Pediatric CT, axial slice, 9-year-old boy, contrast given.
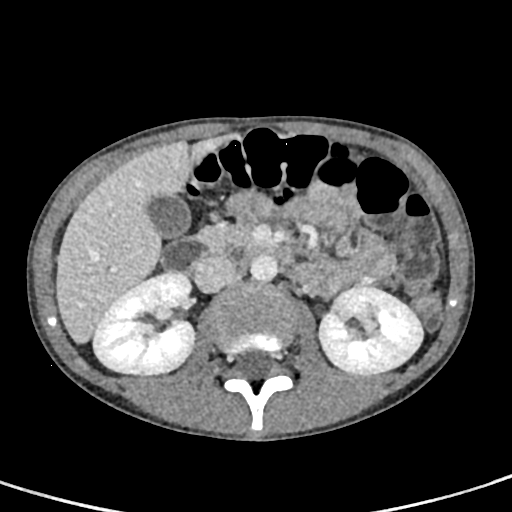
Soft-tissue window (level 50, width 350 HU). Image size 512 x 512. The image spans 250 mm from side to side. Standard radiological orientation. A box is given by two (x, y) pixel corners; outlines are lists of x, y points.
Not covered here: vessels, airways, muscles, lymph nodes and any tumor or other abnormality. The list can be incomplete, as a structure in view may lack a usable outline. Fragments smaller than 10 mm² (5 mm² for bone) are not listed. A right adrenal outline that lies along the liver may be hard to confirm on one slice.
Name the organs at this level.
Spinal canal, liver, gallbladder, pancreas, duodenum, small intestine, large intestine, right kidney and left kidney.
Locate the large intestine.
Outline (259, 125) (268, 126) (284, 136) (309, 133) (343, 142) (364, 156) (379, 156) (391, 161) (411, 180) (433, 210) (441, 234) (437, 248) (441, 255) (439, 293) (444, 318) (438, 329) (429, 333) (409, 305) (404, 286) (396, 273) (399, 264) (394, 243) (362, 220) (363, 211) (356, 201) (354, 177) (358, 163) (355, 160) (348, 157) (326, 158) (317, 166) (311, 185) (303, 191) (285, 184) (281, 190) (274, 191) (238, 188) (224, 182) (219, 187) (210, 187) (199, 199) (189, 199) (183, 194) (191, 171) (203, 157).
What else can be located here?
- Spinal canal: outline (248, 352) (261, 352) (267, 356) (270, 363) (270, 369) (267, 375) (262, 379) (250, 379) (240, 371) (238, 366) (239, 359)
- Liver: outline (233, 133) (239, 135) (224, 140) (197, 160) (180, 190) (161, 192) (147, 198) (145, 214) (160, 246) (154, 266) (106, 306) (85, 341) (75, 340) (60, 313) (56, 281) (64, 236) (82, 202) (109, 175) (139, 156) (176, 143) (193, 145)
- Gallbladder: outline (164, 194) (176, 196) (183, 200) (189, 210) (190, 215) (190, 222) (187, 230) (183, 234) (171, 239) (162, 237) (156, 231) (150, 220) (147, 210) (147, 203) (152, 197)
- Pancreas: outline (228, 226) (241, 226) (246, 228) (249, 231) (250, 235) (249, 241) (246, 243) (229, 243) (219, 246) (212, 246) (205, 242) (199, 236) (199, 232) (205, 227) (224, 228)
- Duodenum: outline (186, 237) (194, 237) (211, 248) (243, 245) (253, 251) (253, 259) (248, 266) (243, 266) (222, 255) (210, 255) (203, 258) (193, 272) (189, 274) (179, 271) (168, 271) (162, 264) (161, 256) (163, 250) (170, 243)
- Small intestine: outline (329, 159) (347, 159) (357, 165) (352, 184) (353, 199) (360, 211) (359, 221) (393, 246) (396, 256) (393, 273) (398, 280) (394, 290) (379, 286) (375, 277) (366, 275) (326, 298) (286, 276) (273, 254) (298, 250) (320, 252) (337, 261) (347, 260) (360, 249) (360, 236) (354, 231) (326, 232) (302, 222) (283, 228) (262, 223) (248, 227) (224, 211) (225, 202) (240, 191) (262, 190) (278, 194) (287, 187) (304, 193) (315, 183) (318, 168)
- Right kidney: outline (169, 274) (187, 277) (190, 283) (188, 294) (178, 305) (159, 307) (143, 313) (138, 319) (145, 324) (149, 334) (156, 337) (180, 321) (188, 322) (195, 334) (189, 355) (174, 369) (158, 374) (130, 374) (109, 368) (94, 351) (94, 337) (103, 314) (134, 287)
- Left kidney: outline (360, 286) (377, 288) (401, 300) (414, 313) (423, 330) (421, 343) (406, 361) (392, 369) (367, 375) (352, 373) (336, 365) (320, 341) (321, 321) (332, 309) (338, 295)
- Skeleton: (48, 318)-(55, 325); outline (280, 375) (288, 377) (291, 380) (292, 385) (287, 389) (277, 390) (271, 394) (264, 404) (262, 410) (261, 429) (253, 429) (253, 416) (246, 399) (239, 391) (230, 391) (224, 385) (230, 379) (243, 379) (247, 382) (252, 393) (256, 396) (260, 393) (262, 386) (268, 379); (249, 335)-(279, 350)
- Outer skin contour: outline (279, 116) (336, 118) (388, 130) (419, 147) (444, 174) (465, 214) (475, 265) (471, 312) (450, 358) (419, 390) (380, 413) (339, 429) (275, 441) (220, 439) (167, 429) (119, 411) (86, 392) (50, 357) (36, 332) (28, 305) (26, 265) (30, 239) (38, 217) (55, 188) (78, 164) (98, 150) (148, 128) (204, 117) (264, 119)